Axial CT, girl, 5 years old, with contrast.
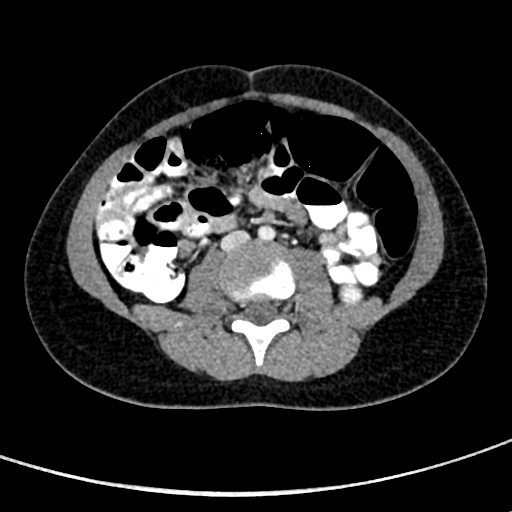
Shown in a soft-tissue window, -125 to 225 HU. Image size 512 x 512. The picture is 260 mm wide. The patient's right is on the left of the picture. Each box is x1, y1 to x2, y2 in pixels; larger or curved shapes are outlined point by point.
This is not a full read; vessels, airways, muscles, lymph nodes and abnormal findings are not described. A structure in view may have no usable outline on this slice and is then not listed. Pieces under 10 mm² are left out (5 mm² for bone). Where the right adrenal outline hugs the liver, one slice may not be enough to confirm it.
Structures:
| Structure | Location |
|---|---|
| Small intestine | outline [161, 134, 176, 136, 184, 161, 216, 176, 229, 195, 246, 192, 274, 148, 281, 143, 302, 172, 336, 187, 349, 209, 368, 212, 377, 252, 386, 268, 385, 274, 369, 287, 351, 280, 331, 281, 324, 254, 308, 228, 294, 223, 279, 211, 246, 202, 239, 209, 238, 227, 224, 233, 189, 237, 139, 214, 131, 222, 127, 237, 99, 237, 94, 220, 102, 190, 142, 140] |
| Large intestine | outline [141, 217, 156, 226, 172, 230, 179, 236, 174, 260, 183, 269, 184, 283, 178, 294, 166, 302, 154, 301, 118, 283, 108, 271, 98, 247, 103, 239, 129, 240, 135, 221]; outline [246, 99, 263, 100, 304, 115, 326, 113, 350, 118, 382, 139, 407, 169, 419, 199, 417, 232, 407, 253, 397, 260, 390, 259, 378, 242, 372, 210, 355, 196, 352, 182, 333, 183, 304, 170, 296, 163, 283, 140, 274, 145, 262, 164, 242, 174, 221, 174, 188, 161, 180, 144, 183, 130, 211, 108] |
| Left kidney | x1=338 y1=283 x2=363 y2=304 |
| Bones | outline [238, 320, 249, 322, 257, 326, 264, 326, 275, 320, 283, 320, 288, 325, 285, 330, 277, 333, 270, 340, 265, 349, 263, 359, 261, 362, 258, 362, 256, 360, 254, 351, 247, 337, 243, 333, 236, 331, 233, 328, 233, 324]; x1=250 y1=263 x2=293 y2=297 |
| Skin surface | outline [208, 64, 243, 68, 307, 64, 334, 70, 384, 98, 440, 154, 455, 176, 475, 218, 487, 267, 487, 291, 481, 319, 466, 349, 445, 373, 402, 397, 354, 409, 304, 410, 260, 406, 167, 409, 136, 405, 99, 393, 70, 376, 50, 356, 34, 329, 24, 291, 28, 246, 49, 198, 93, 138, 128, 101, 165, 76] |